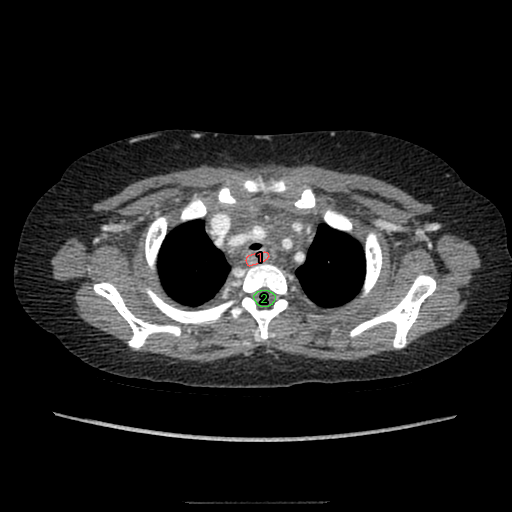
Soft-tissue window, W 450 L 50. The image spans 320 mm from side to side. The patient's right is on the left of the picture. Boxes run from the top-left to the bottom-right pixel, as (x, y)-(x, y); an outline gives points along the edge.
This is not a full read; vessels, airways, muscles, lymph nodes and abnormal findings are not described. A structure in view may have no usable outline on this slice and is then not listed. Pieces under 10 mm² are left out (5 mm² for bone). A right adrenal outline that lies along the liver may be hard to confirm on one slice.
Transverse CT slice, female, 7 years old, with intravenous contrast.
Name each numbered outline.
1: esophagus
2: spinal canal
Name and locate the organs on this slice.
Spinal canal at (253, 290)-(275, 306). The right lung is at outline (192, 220) (203, 222) (207, 236) (223, 254) (229, 266) (225, 280) (215, 294) (194, 306) (172, 298) (164, 289) (158, 272) (158, 255) (167, 235). Left lung at outline (321, 224) (354, 239) (360, 245) (365, 261) (365, 274) (358, 292) (348, 301) (333, 307) (325, 307) (314, 302) (305, 293) (296, 275) (296, 270) (306, 260) (308, 250). Esophagus: (245, 251)-(269, 266). Bones: outline (101, 283) (109, 283) (116, 289) (123, 300) (124, 305) (135, 318) (145, 323) (156, 326) (176, 326) (180, 330) (179, 335) (168, 331) (152, 332) (146, 336) (144, 342) (138, 348) (133, 347) (129, 344) (130, 340) (134, 335) (131, 326) (107, 298) (95, 291) (94, 285); outline (159, 218) (163, 218) (166, 222) (166, 232) (150, 265) (146, 259) (145, 253) (146, 237) (152, 224); outline (148, 292) (155, 294) (166, 304) (176, 309) (188, 312) (192, 312) (198, 309) (211, 308) (229, 302) (232, 303) (223, 316) (215, 320) (209, 320) (208, 321) (210, 322) (186, 324) (166, 314) (155, 303); (182, 200)-(206, 219); (218, 188)-(235, 204); (232, 308)-(240, 317); outline (246, 297) (254, 301) (255, 308) (258, 311) (271, 310) (274, 304) (281, 299) (287, 302) (286, 307) (269, 321) (267, 325) (268, 336) (264, 339) (261, 337) (261, 332) (257, 321) (242, 305) (242, 300); (243, 265)-(287, 294); (245, 181)-(257, 191); (273, 182)-(285, 190); (294, 189)-(314, 208); (324, 211)-(352, 229); outline (422, 275) (428, 276) (434, 280) (435, 289) (421, 303) (418, 316) (407, 331) (403, 346) (394, 346) (393, 341) (397, 331) (397, 325) (390, 320) (377, 323) (356, 335) (352, 336) (350, 334) (351, 331) (360, 324) (379, 317) (395, 308) (407, 295) (415, 280); (365, 235)-(382, 291). Skin surface at outline (171, 129) (233, 134) (361, 130) (386, 134) (425, 148) (489, 200) (503, 219) (511, 255) (510, 297) (503, 313) (485, 334) (450, 358) (417, 373) (391, 379) (212, 389) (128, 379) (89, 366) (35, 322) (18, 299) (14, 264) (22, 228) (36, 202) (83, 155) (124, 138).